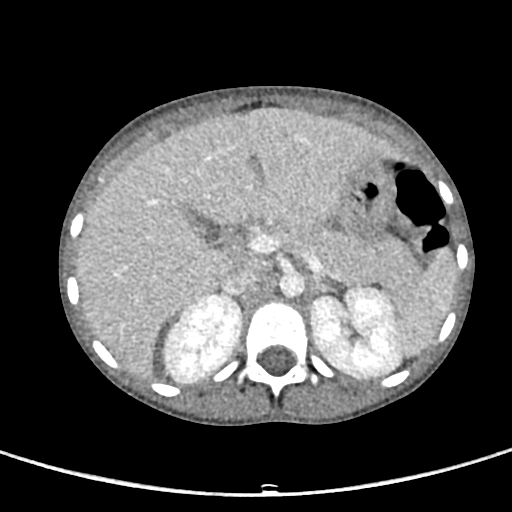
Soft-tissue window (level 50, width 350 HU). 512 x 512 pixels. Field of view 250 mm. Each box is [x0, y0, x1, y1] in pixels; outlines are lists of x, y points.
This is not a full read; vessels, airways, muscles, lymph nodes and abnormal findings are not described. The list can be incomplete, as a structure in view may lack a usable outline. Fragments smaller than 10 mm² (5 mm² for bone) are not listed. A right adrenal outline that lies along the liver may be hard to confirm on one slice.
Transverse CT slice, girl aged 5, with contrast.
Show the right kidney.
Outline 214,293 231,298 241,310 242,327 237,345 229,359 208,378 191,383 178,382 168,374 163,364 162,346 166,336 191,304.
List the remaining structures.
Spinal canal: [261, 347, 294, 375]
Liver: outline 266,109 298,110 351,123 393,145 406,158 397,159 379,153 358,158 343,182 331,215 308,231 293,230 277,219 265,217 227,225 209,213 183,203 181,213 192,233 206,247 223,253 231,261 232,268 217,291 204,293 165,319 155,337 154,376 150,379 138,377 109,352 86,317 77,264 88,211 102,190 123,169 160,142 217,118
Gallbladder: outline 185,205 207,214 221,226 222,234 217,243 207,243 194,232 184,215 183,207
Spleen: outline 447,247 451,249 455,259 453,298 441,325 430,342 416,355 405,357 400,346 397,321 404,315 414,299 427,268
Stomach: outline 368,156 377,156 389,175 393,190 392,213 387,223 379,231 373,234 361,234 349,229 336,210 340,194 354,164 359,159
Pancreas: [250, 227, 261, 235]; outline 325,230 339,232 367,246 388,240 401,243 423,271 406,309 400,312 394,307 380,282 353,285 341,281 328,271 314,252 292,243 283,243 276,235 278,232 313,233
Small intestine: [348, 230, 389, 244]; [391, 220, 405, 236]
Large intestine: outline 396,161 411,162 420,167 432,181 445,204 451,238 431,259 425,259 418,253 396,214 396,190 390,174 391,166
Left kidney: outline 364,286 377,288 386,297 395,321 401,359 397,367 385,375 356,378 335,368 319,351 312,335 310,314 312,304 318,297 333,296 338,299 347,290
Bones: [67, 277, 78, 303]; [70, 214, 82, 236]; [93, 341, 117, 367]; [152, 383, 179, 396]; [214, 361, 237, 381]; outline 271,303 283,304 296,311 301,317 307,339 304,362 299,365 304,369 305,377 300,382 283,385 277,394 268,383 255,381 247,373 240,378 248,365 246,338 252,318 260,308 with a hole 276,343 290,348 298,357 298,363 285,375 279,377 270,375 255,362 256,354 259,351; [312, 356, 332, 376]; [382, 371, 408, 386]; [439, 182, 452, 203]; [439, 313, 455, 340]; [457, 245, 467, 268]
Skin surface: outline 262,85 338,90 369,99 394,112 421,136 445,169 459,195 469,225 474,253 473,285 465,319 448,354 415,390 352,419 321,424 226,426 200,424 168,415 112,383 84,352 64,312 58,278 62,224 82,176 104,144 135,117 171,100 222,88